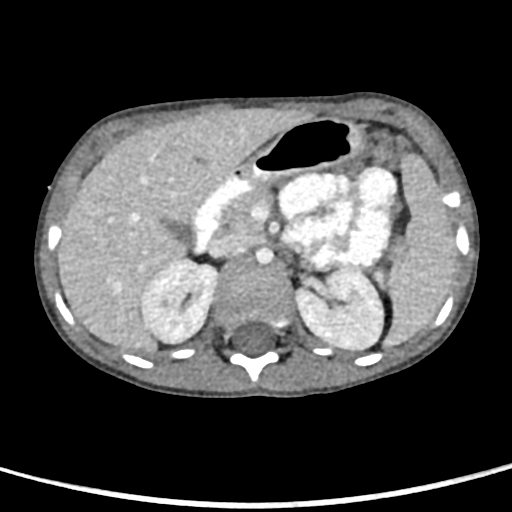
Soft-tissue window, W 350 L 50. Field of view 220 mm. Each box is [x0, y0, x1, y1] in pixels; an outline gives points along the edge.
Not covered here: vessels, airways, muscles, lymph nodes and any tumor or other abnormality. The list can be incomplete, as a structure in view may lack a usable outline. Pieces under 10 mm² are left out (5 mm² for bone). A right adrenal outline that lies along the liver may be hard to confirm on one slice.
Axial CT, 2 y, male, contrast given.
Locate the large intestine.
Outline 375,128 387,128 395,135 404,134 412,144 413,150 404,152 399,158 398,171 390,171 384,167 367,165 359,172 357,178 345,173 330,171 334,167 362,155 368,145 368,133; 3.6 cm².
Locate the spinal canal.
At [235, 319, 274, 355].
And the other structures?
Liver: outline 258,108 301,110 315,115 278,131 243,159 204,196 193,212 191,223 166,216 158,220 187,250 187,255 154,272 141,292 139,315 145,329 155,339 157,349 151,352 122,347 88,330 70,307 57,261 64,220 88,174 111,149 138,132 203,114; 48.1 cm²
Right kidney: outline 183,261 212,267 216,272 216,282 207,312 198,330 183,341 169,343 148,329 142,316 141,301 146,287 156,274; 8.5 cm²
Gallbladder: [161, 218, 190, 246]
Duodenum: outline 241,166 245,166 250,170 256,178 258,185 227,207 221,225 211,239 205,253 201,255 194,253 191,246 191,238 196,211 215,187; 4.5 cm²
Pancreas: outline 262,183 267,185 271,190 273,202 269,206 263,201 254,204 249,211 249,215 263,225 263,231 259,235 232,234 221,238 216,238 224,223 227,211 241,199 257,190; [386, 235, 403, 261]; 3.4 cm²
Stomach: outline 319,116 340,118 359,126 365,135 362,152 346,161 295,173 274,182 259,179 246,161 268,146 284,130; 9.1 cm²
Small intestine: outline 368,167 382,168 391,173 401,193 399,223 389,238 384,258 392,265 385,293 370,276 357,268 318,269 286,244 281,238 284,215 275,195 276,185 291,176 329,172 357,180 363,169; 20.2 cm²
Left kidney: outline 339,269 353,269 363,274 381,302 382,328 375,342 369,347 349,349 322,339 308,327 296,304 296,290 301,287 310,290 330,308 335,303 347,304 347,301 333,295 326,283 326,276; 9.0 cm²
Spleen: outline 408,153 414,153 424,161 437,186 453,238 454,266 447,289 429,319 407,338 383,349 381,346 393,318 389,281 402,255 406,227 412,218 401,175 401,161; 14.7 cm²
Bones: [48, 226, 61, 248]; [56, 294, 73, 323]; [124, 355, 152, 368]; [173, 349, 193, 358]; outline 268,352 274,352 278,357 274,362 269,362 264,365 258,373 257,378 255,380 251,378 247,370 242,365 235,364 230,360 230,358 237,353 240,353 248,358 254,359; [316, 350, 329, 353]; [355, 354, 381, 365]; [436, 298, 452, 324]; [443, 192, 459, 206]; [456, 228, 468, 253]
Skin surface: outline 360,91 388,94 425,112 451,144 473,195 479,225 475,283 460,320 435,350 401,371 338,391 298,397 204,398 161,393 128,383 94,367 65,343 50,322 40,299 34,269 34,242 38,215 48,186 70,148 87,129 114,112 157,102 228,96 314,96